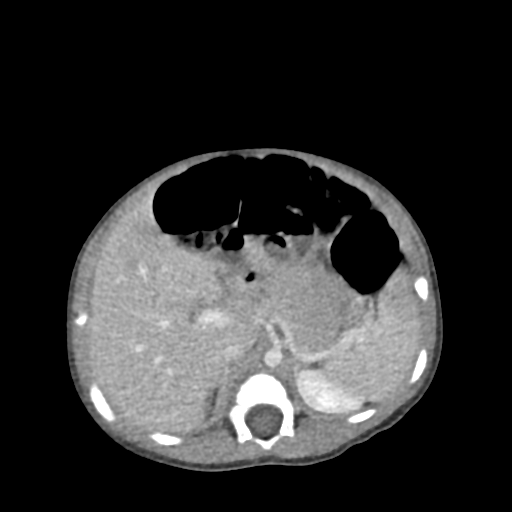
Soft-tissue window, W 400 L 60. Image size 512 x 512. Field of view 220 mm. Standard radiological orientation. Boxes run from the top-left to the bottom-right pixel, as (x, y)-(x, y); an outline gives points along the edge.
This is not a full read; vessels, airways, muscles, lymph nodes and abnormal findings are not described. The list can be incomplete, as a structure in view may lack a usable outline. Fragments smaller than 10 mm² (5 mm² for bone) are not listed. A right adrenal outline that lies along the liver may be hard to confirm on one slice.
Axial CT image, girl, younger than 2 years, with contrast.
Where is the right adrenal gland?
At (206, 366)-(229, 413).
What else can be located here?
Spinal canal: outline (259, 404) (273, 405) (279, 411) (281, 416) (281, 421) (278, 429) (270, 435) (258, 436) (254, 434) (246, 424) (247, 413) (251, 408)
Liver: outline (146, 196) (149, 198) (149, 217) (160, 236) (174, 248) (211, 265) (224, 292) (247, 303) (255, 329) (246, 355) (234, 363) (225, 364) (207, 391) (201, 424) (179, 433) (144, 430) (119, 417) (96, 381) (90, 356) (90, 308) (98, 257) (117, 222); 46.5 cm²
Spleen: outline (402, 274) (409, 279) (417, 307) (418, 338) (415, 352) (401, 384) (387, 396) (367, 402) (324, 370) (337, 367) (352, 353) (371, 325) (390, 286); 11.2 cm²
Stomach: outline (251, 258) (266, 260) (273, 264) (298, 264) (309, 269) (316, 288) (312, 301) (303, 307) (295, 307) (288, 299) (280, 295) (261, 292) (245, 293) (238, 290) (229, 280) (229, 271) (234, 265); 5.3 cm²
Pancreas: outline (269, 296) (278, 296) (287, 301) (290, 306) (294, 322) (302, 330) (322, 336) (340, 335) (341, 337) (319, 351) (304, 354) (299, 353) (295, 348) (290, 329) (282, 319) (265, 319) (256, 314) (255, 309) (257, 304); (322, 349)-(351, 368); 3.5 cm²
Small intestine: outline (242, 200) (293, 210) (306, 217) (326, 236) (325, 254) (329, 266) (351, 294) (337, 333) (309, 331) (294, 318) (293, 309) (307, 307) (317, 296) (316, 279) (307, 265) (273, 262) (262, 257) (242, 259) (227, 270) (228, 282) (241, 294) (237, 296) (226, 291) (218, 270) (201, 257) (218, 248) (232, 231) (238, 221); outline (264, 152) (288, 154) (310, 160) (362, 188) (370, 194) (376, 204) (361, 210) (354, 209) (309, 178) (290, 176) (274, 171) (254, 155); 19.2 cm²
Large intestine: outline (228, 154) (252, 157) (277, 174) (309, 180) (357, 212) (377, 208) (388, 216) (405, 249) (407, 264) (388, 284) (366, 323) (354, 327) (344, 325) (353, 295) (329, 262) (328, 236) (305, 215) (291, 208) (242, 199) (232, 229) (214, 250) (204, 255) (178, 247) (163, 236) (151, 214) (151, 197) (156, 187) (192, 164); 30.9 cm²
Left adrenal gland: (284, 357)-(303, 380)
Left kidney: outline (303, 369) (317, 370) (326, 375) (354, 395) (360, 401) (359, 407) (352, 411) (340, 413) (321, 412) (311, 408) (302, 398) (297, 387) (297, 377) (299, 372); 3.5 cm²
Bones: (90, 385)-(113, 420); (151, 433)-(180, 445); outline (257, 374) (266, 374) (278, 381) (283, 387) (285, 395) (293, 408) (291, 427) (293, 435) (280, 436) (267, 449) (256, 440) (266, 442) (280, 434) (284, 415) (278, 406) (272, 403) (261, 402) (247, 409) (243, 416) (243, 421) (251, 434) (251, 438) (243, 442) (238, 440) (238, 432) (230, 416) (230, 412) (237, 404) (237, 394) (241, 386); (349, 410)-(374, 422); (411, 350)-(426, 381); (415, 278)-(427, 299)
Skin surface: outline (259, 147) (282, 148) (340, 162) (378, 182) (401, 203) (425, 239) (437, 276) (443, 320) (437, 367) (425, 392) (400, 419) (376, 435) (323, 461) (305, 465) (273, 464) (227, 471) (198, 471) (147, 459) (121, 447) (98, 427) (84, 408) (72, 382) (66, 355) (66, 298) (72, 269) (96, 223) (123, 194) (140, 182) (194, 156)